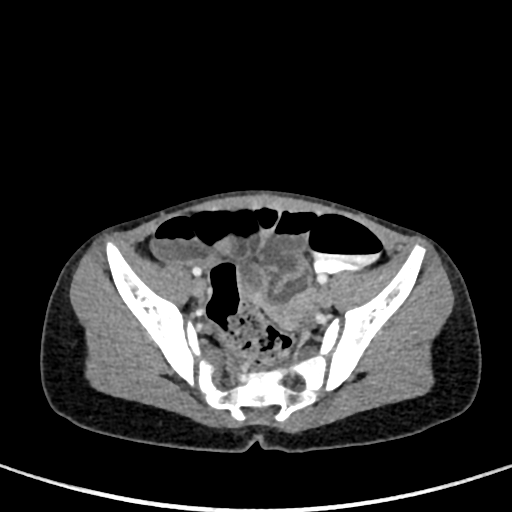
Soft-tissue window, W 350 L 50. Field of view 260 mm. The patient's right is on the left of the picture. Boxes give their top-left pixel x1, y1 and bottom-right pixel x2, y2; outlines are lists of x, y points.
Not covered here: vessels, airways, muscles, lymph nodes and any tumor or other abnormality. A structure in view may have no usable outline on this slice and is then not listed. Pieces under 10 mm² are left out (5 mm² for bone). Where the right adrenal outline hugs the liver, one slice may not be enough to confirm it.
Axial CT, 6-year-old female, with contrast.
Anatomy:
| Label | Position |
|---|---|
| Small intestine | x1=150 y1=214 x2=219 y2=265; outline [260, 206, 351, 216, 379, 236, 383, 251, 375, 262, 360, 270, 313, 273, 317, 303, 315, 317, 301, 329, 285, 330, 244, 296, 238, 262, 230, 254, 233, 240, 250, 240, 261, 231, 255, 211] |
| Large intestine | x1=190 y1=208 x2=259 y2=255 |
| Rectum | outline [224, 260, 237, 265, 243, 298, 256, 306, 276, 327, 293, 337, 293, 347, 281, 361, 272, 365, 251, 365, 232, 355, 226, 350, 218, 330, 205, 317, 204, 305, 209, 295, 207, 273, 212, 265] |
| Skeleton | outline [109, 244, 119, 251, 146, 286, 177, 308, 183, 328, 190, 325, 194, 329, 198, 352, 192, 357, 192, 382, 173, 368, 120, 295, 108, 261]; outline [334, 321, 338, 326, 337, 338, 332, 348, 322, 355, 325, 362, 323, 381, 314, 391, 314, 399, 310, 403, 295, 409, 287, 417, 279, 420, 277, 416, 281, 407, 277, 403, 243, 405, 240, 408, 243, 417, 237, 419, 228, 409, 214, 407, 207, 401, 199, 381, 202, 362, 210, 367, 211, 382, 221, 392, 245, 385, 253, 374, 269, 372, 280, 374, 278, 383, 283, 388, 294, 394, 302, 392, 306, 388, 306, 380, 295, 368, 322, 354, 325, 333]; outline [417, 246, 424, 252, 409, 293, 372, 337, 349, 375, 336, 387, 329, 389, 327, 380, 330, 364, 344, 330, 346, 313, 366, 304, 380, 293, 396, 276] |
| Outer skin contour | outline [238, 190, 275, 190, 310, 196, 410, 228, 437, 243, 459, 270, 477, 322, 481, 375, 470, 405, 453, 419, 408, 437, 305, 453, 265, 449, 213, 453, 159, 447, 88, 431, 60, 416, 44, 394, 39, 353, 48, 300, 71, 255, 91, 236, 115, 224] |